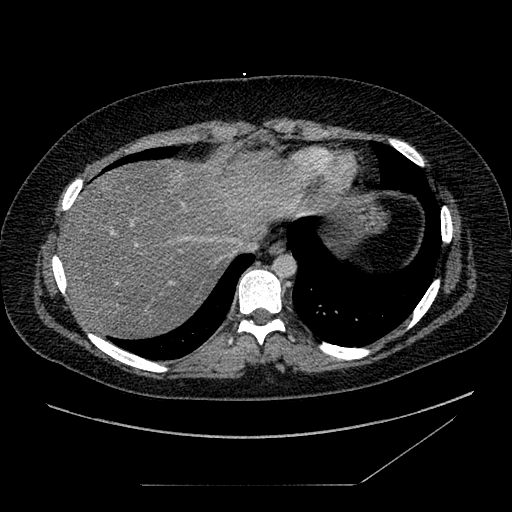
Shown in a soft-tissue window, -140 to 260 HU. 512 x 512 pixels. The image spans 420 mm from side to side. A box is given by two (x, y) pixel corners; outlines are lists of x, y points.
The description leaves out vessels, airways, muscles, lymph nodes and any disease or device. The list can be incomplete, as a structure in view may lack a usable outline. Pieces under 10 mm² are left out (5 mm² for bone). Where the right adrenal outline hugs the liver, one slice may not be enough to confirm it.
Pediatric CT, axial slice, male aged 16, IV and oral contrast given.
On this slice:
Spinal canal: (252, 308)-(268, 324)
Right lung: outline (241, 254) (251, 254) (253, 260) (239, 275) (224, 318) (216, 329) (190, 352) (172, 359) (152, 359) (125, 349) (115, 342) (117, 339) (154, 338) (182, 325) (203, 304) (234, 259); outline (164, 147) (175, 148) (175, 152) (167, 157) (139, 159) (136, 161) (129, 161) (126, 163) (118, 163) (119, 160) (130, 154) (135, 154) (152, 148); about 28.4 cm² on this slice
Left lung: outline (373, 142) (391, 147) (422, 171) (439, 208) (441, 241) (431, 281) (410, 313) (370, 343) (339, 345) (319, 337) (302, 320) (294, 306) (292, 292) (298, 260) (292, 254) (288, 228) (301, 218) (309, 218) (311, 231) (326, 250) (344, 268) (360, 274) (388, 276) (413, 262) (424, 241) (426, 212) (418, 197) (411, 192) (381, 186) (380, 163) (371, 145); about 85.7 cm² on this slice
Heart: outline (326, 140) (359, 140) (365, 143) (375, 157) (378, 174) (370, 184) (347, 196) (322, 200) (301, 198) (284, 170) (284, 159) (290, 151) (302, 144); about 31.3 cm² on this slice
Esophagus: (270, 243)-(283, 254)
Liver: outline (222, 146) (273, 151) (289, 189) (303, 202) (290, 217) (273, 221) (253, 252) (234, 256) (202, 304) (175, 328) (152, 337) (126, 339) (88, 327) (72, 304) (64, 265) (58, 254) (62, 229) (78, 196) (94, 179) (119, 166) (157, 159) (204, 164); about 207.0 cm² on this slice
Stomach: (355, 204)-(384, 234); about 4.9 cm² on this slice
Skeleton: (52, 257)-(65, 291); outline (77, 180) (81, 181) (81, 188) (72, 204) (65, 209) (62, 206) (64, 195) (70, 185); outline (91, 334) (125, 352) (138, 356) (159, 366) (162, 366) (165, 369) (163, 371) (150, 371) (124, 363) (101, 350) (90, 339) (89, 336); outline (245, 320) (251, 321) (256, 326) (263, 326) (273, 320) (279, 320) (283, 324) (284, 328) (282, 330) (276, 329) (268, 332) (263, 340) (259, 342) (251, 332) (238, 330) (241, 322); (239, 270)-(281, 313); (322, 344)-(366, 359); outline (392, 140) (402, 142) (409, 146) (419, 155) (423, 163) (420, 165) (399, 151) (391, 143); outline (437, 280) (439, 282) (439, 286) (433, 300) (421, 317) (415, 323) (410, 325) (414, 317) (414, 310) (431, 285); (440, 207)-(452, 241)
Outer skin contour: outline (275, 74) (335, 76) (398, 92) (438, 114) (476, 149) (499, 185) (510, 219) (510, 290) (503, 316) (494, 331) (464, 353) (382, 385) (340, 395) (268, 403) (165, 401) (130, 395) (77, 375) (31, 349) (12, 326) (2, 296) (1, 224) (19, 188) (50, 147) (87, 115) (139, 92) (194, 80)